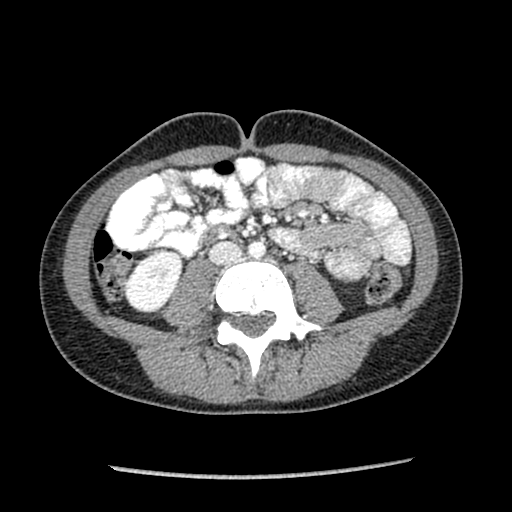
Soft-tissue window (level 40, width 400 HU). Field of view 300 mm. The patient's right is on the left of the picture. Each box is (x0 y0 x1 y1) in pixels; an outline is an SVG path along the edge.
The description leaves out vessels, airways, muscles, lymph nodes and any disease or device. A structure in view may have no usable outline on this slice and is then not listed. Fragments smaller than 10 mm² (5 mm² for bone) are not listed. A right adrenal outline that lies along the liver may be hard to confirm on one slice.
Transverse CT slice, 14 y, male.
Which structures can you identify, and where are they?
Small intestine: outline M241 156L260 158L268 166L288 162L333 167L361 178L392 201L406 224L412 248L408 262L400 266L376 257L361 277L344 280L332 275L322 261L286 250L269 237V228L354 221L348 215L332 211L325 202L308 199L284 207L256 208L236 225L218 224L205 235L199 249L189 258L169 247L135 252L114 241L108 228L110 211L116 199L131 186L168 167L184 170L206 167L216 175L231 176L236 171L237 158Z; 71.8 cm². The large intestine is at outline M103 222H105L104 228L116 247L133 255V264L124 280L121 296L115 303L108 302L104 297L96 277L92 260L93 237L96 230Z; (213 160 234 174); (364 261 405 306); 12.4 cm². The right kidney is at outline M161 251H173L181 258V272L178 281L169 297L159 308L149 312L140 311L129 303L125 294L126 283L141 261Z; 8.6 cm². Bones: outline M254 261L271 264L283 274L291 290L297 315L320 329H311L300 339L292 331L286 340L271 339L260 356L258 370L252 374L249 358L240 345L235 342L222 344L217 340L218 327L226 322L246 336L255 338L274 324L276 314L269 309L255 314L248 311H226L218 304L213 292L227 269Z. The skin surface is at outline M278 110H304L343 124L405 165L440 200L453 224L462 266L461 302L451 333L442 348L423 368L388 389L342 405L299 413L213 415L177 411L121 397L87 380L55 346L40 302L42 250L62 207L97 171L146 133L172 118L194 112H216L246 126Z.